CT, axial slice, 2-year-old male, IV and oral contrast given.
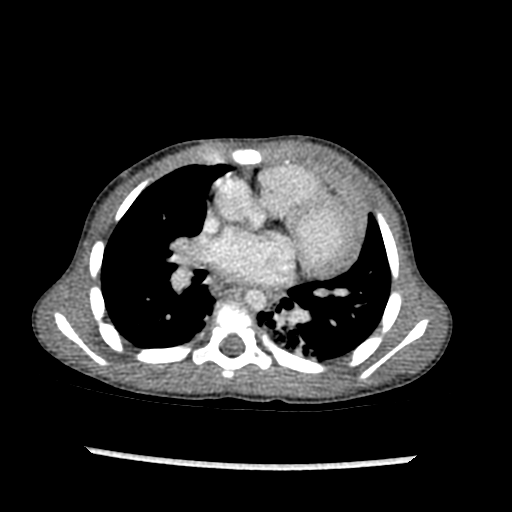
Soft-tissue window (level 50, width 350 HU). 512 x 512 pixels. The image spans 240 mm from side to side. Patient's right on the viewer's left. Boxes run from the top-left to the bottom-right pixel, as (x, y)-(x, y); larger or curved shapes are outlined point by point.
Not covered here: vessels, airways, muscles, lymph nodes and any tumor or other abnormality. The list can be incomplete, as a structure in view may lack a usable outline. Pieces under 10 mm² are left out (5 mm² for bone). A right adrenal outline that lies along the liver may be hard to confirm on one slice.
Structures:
| Label | Position |
|---|---|
| Spinal canal | (220, 333)-(243, 354) |
| Right lung | outline (218, 165) (225, 171) (209, 183) (184, 181) (171, 191) (175, 196) (181, 188) (202, 190) (205, 213) (197, 233) (178, 235) (167, 242) (169, 254) (163, 259) (166, 264) (173, 265) (167, 281) (178, 297) (186, 290) (192, 292) (201, 287) (207, 292) (209, 306) (201, 318) (203, 325) (181, 343) (138, 345) (119, 331) (106, 306) (102, 288) (106, 247) (124, 215) (151, 185) (186, 166) |
| Left lung | outline (371, 219) (377, 225) (389, 271) (387, 298) (377, 322) (356, 345) (338, 355) (328, 356) (314, 347) (309, 339) (304, 338) (303, 327) (326, 311) (324, 308) (314, 311) (319, 302) (325, 298) (348, 298) (354, 292) (349, 287) (331, 287) (327, 283) (348, 272) (359, 260) (362, 249) (366, 246) (366, 234) with a hole (365, 300) (368, 304) (354, 311) (355, 326) (347, 312) (352, 309) (352, 303) |
| Heart | outline (278, 163) (298, 164) (314, 173) (349, 215) (353, 240) (347, 265) (340, 275) (288, 286) (269, 286) (222, 273) (216, 268) (212, 246) (217, 184) (239, 170) |
| Esophagus | (216, 278)-(243, 299) |
| Skeleton | outline (56, 313) (61, 314) (65, 318) (70, 327) (88, 349) (105, 362) (103, 364) (98, 363) (83, 348) (62, 332) (56, 322); (89, 242)-(103, 275); (90, 288)-(103, 319); (100, 324)-(121, 350); outline (143, 182) (146, 183) (145, 185) (140, 190) (124, 213) (117, 219) (117, 211) (124, 200) (135, 188); (139, 348)-(189, 363); outline (225, 307) (229, 307) (233, 311) (238, 310) (239, 313) (243, 312) (249, 318) (250, 323) (247, 327) (254, 333) (253, 336) (256, 346) (270, 358) (271, 362) (268, 367) (263, 369) (257, 364) (250, 362) (239, 368) (231, 369) (232, 375) (227, 377) (223, 374) (225, 369) (212, 360) (206, 360) (201, 363) (194, 361) (194, 352) (209, 343) (213, 329) (220, 325) (217, 319) (219, 312) with a hole (230, 332) (237, 333) (245, 344) (245, 351) (236, 358) (226, 357) (217, 348) (220, 341); (233, 150)-(261, 163); outline (264, 334) (268, 335) (269, 338) (279, 349) (296, 355) (305, 360) (309, 360) (317, 364) (321, 369) (313, 373) (303, 372) (281, 365) (274, 354) (262, 344) (262, 338) (264, 341) (266, 340); (352, 338)-(380, 365); outline (424, 319) (427, 322) (423, 333) (419, 337) (395, 351) (366, 377) (363, 378) (361, 376) (366, 370) (400, 344) (415, 326); outline (379, 216) (383, 218) (389, 228) (395, 243) (398, 255) (398, 272) (396, 275) (394, 275) (390, 266) (382, 232) (380, 229) (378, 218); (383, 295)-(400, 331) |
| Outer skin contour | outline (278, 135) (313, 136) (347, 149) (372, 168) (395, 196) (407, 222) (417, 265) (444, 302) (451, 319) (447, 345) (430, 369) (401, 387) (336, 403) (300, 405) (186, 400) (143, 395) (109, 386) (68, 367) (42, 346) (32, 322) (36, 303) (68, 265) (90, 208) (116, 176) (143, 158) (181, 142) |